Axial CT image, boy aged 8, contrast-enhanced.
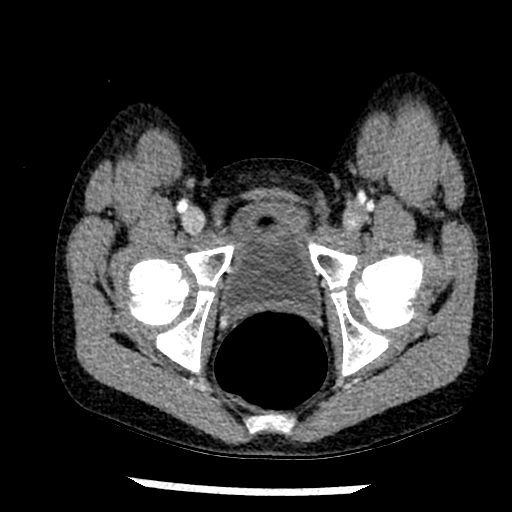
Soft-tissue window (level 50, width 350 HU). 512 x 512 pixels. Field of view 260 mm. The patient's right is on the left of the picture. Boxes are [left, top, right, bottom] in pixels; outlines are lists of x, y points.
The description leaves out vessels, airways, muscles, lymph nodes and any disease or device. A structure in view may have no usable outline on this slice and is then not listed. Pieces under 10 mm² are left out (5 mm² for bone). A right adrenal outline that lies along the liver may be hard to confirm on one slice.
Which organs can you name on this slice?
Large intestine, urinary bladder, rectum, right femoral head and left femoral head.
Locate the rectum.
Outline 262,309 282,309 305,316 316,326 328,350 330,367 325,386 308,403 294,411 262,413 246,409 224,395 212,375 212,359 224,336 242,319; 25.2 cm².
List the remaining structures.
- Large intestine: outline 263,207 276,208 280,210 285,216 285,229 279,236 274,238 266,238 260,236 254,230 252,226 252,221 257,212; 2.3 cm²
- Urinary bladder: outline 252,204 257,205 257,210 250,219 251,229 266,240 275,240 286,231 287,218 282,205 299,206 305,210 307,220 301,244 319,294 320,304 315,311 262,307 229,312 224,308 224,289 238,254 235,217 239,210; 18.4 cm²
- Right femoral head: outline 156,259 177,265 180,277 188,289 180,312 170,321 159,325 140,321 133,316 130,309 132,295 129,279 132,269 141,262; 8.1 cm²
- Left femoral head: outline 395,256 409,256 417,260 421,264 421,278 414,295 409,300 413,305 410,318 399,326 382,328 371,323 366,317 356,298 356,287 363,282 362,271 366,267; 9.4 cm²
- Other bones: outline 200,291 211,292 213,298 207,312 201,335 199,368 193,371 165,354 158,347 156,341 160,334 173,329 191,315 196,305 197,295; outline 223,246 230,246 232,248 232,254 228,267 220,275 214,285 210,286 199,283 195,274 186,261 186,256 195,252 210,250; outline 261,416 280,416 290,424 290,427 285,431 268,423 262,428 252,431 252,421 255,418; outline 312,244 322,246 356,258 356,264 349,274 345,285 335,288 331,288 329,286 327,280 315,268 312,262 309,249; outline 340,291 345,293 351,316 359,324 382,336 387,341 386,348 379,355 356,371 348,374 342,371 344,357 342,330 338,312 332,298 333,293
- Skin surface: outline 401,72 423,76 448,101 467,143 485,212 491,256 493,334 487,362 462,405 449,417 417,431 355,453 319,459 235,458 201,453 104,419 80,406 66,389 54,357 52,300 56,242 78,169 111,119 133,104 156,106 178,124 203,159 215,167 251,158 287,158 322,166 335,156 371,94 385,80